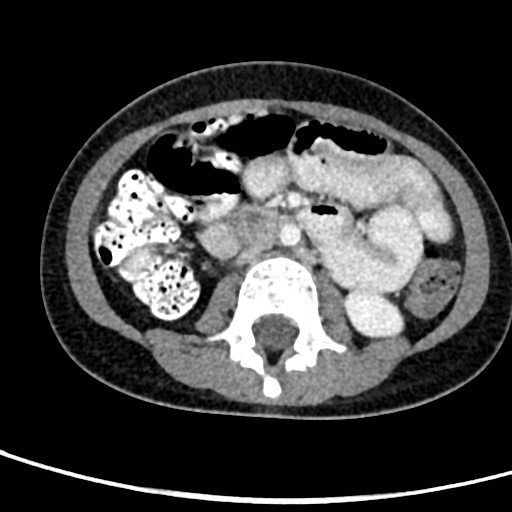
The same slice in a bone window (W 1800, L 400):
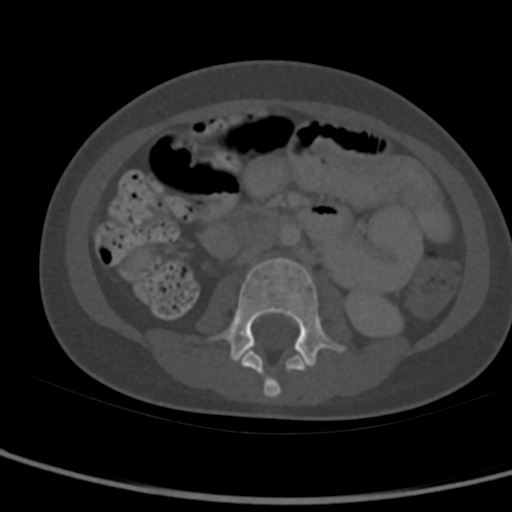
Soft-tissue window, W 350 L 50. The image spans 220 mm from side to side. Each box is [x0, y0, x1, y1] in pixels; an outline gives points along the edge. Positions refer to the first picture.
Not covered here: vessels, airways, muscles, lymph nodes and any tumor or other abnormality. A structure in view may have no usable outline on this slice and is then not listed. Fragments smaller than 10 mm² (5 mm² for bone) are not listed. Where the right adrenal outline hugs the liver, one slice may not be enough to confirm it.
Transverse CT slice, 6 y, female, contrast given.
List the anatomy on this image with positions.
| Structure | Location |
|---|---|
| Large intestine | outline 129,170 140,170 150,175 170,194 204,197 208,202 208,207 192,222 179,224 179,246 191,254 190,263 199,283 199,293 193,306 177,319 165,320 155,315 135,296 119,271 114,267 104,267 95,253 94,231 107,218 107,209 116,194 118,181; outline 250,109 265,110 265,113 252,119 238,120 226,127 213,139 217,148 234,154 241,160 242,167 238,173 209,160 200,159 196,156 191,147 178,143 180,136 191,122 212,117 223,117; outline 429,245 437,246 444,257 454,260 459,265 460,281 454,293 438,313 429,318 420,318 406,310 404,296 420,256 |
| Right kidney | [124, 247, 152, 271] |
| Small intestine | outline 274,113 283,113 298,120 322,119 345,124 371,130 386,138 394,154 413,158 431,174 452,220 453,236 446,242 437,242 423,233 423,244 413,269 406,282 394,291 344,287 330,273 296,214 312,204 338,203 349,209 355,229 365,235 369,220 382,205 359,205 294,184 264,199 256,199 243,192 239,203 227,214 214,221 201,222 198,219 210,207 209,200 204,195 171,192 144,164 144,152 150,141 160,132 174,129 179,132 176,144 189,148 198,160 240,174 244,169 243,159 217,145 216,138 237,123 |
| Left kidney | [344, 292, 403, 337] |
| Bones | outline 280,257 299,264 309,273 315,286 321,327 327,336 345,349 339,352 328,347 321,348 312,366 307,365 303,370 287,370 286,361 298,353 294,344 299,326 283,313 264,313 251,324 254,338 251,349 262,359 263,373 260,374 231,358 231,346 225,338 211,339 230,326 249,271 261,262; [263, 376, 280, 397] |
| Skin surface | outline 258,60 304,62 334,68 395,92 445,130 485,180 510,223 510,337 490,362 461,387 410,409 357,419 280,419 202,413 156,405 124,394 82,369 58,341 42,300 40,248 50,201 70,161 107,119 152,88 203,68 |